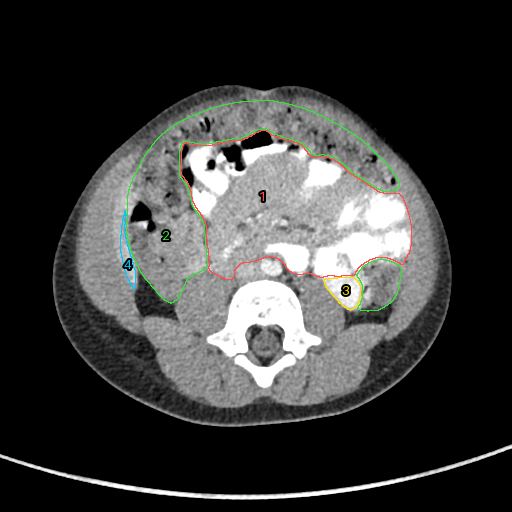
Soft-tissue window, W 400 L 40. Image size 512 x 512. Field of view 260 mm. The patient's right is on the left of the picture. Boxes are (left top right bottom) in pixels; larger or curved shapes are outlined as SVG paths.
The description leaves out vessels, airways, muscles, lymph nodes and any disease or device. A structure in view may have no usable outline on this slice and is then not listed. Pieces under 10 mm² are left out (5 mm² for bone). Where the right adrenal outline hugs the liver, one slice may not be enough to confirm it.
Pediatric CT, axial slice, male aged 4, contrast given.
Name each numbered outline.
1: small intestine
2: large intestine
3: left kidney
4: liver
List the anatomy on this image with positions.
- Liver: outline M125 210L126 215L124 232L133 262V266L135 269L134 288H132L126 276L120 252L121 225Z; 1.5 cm²
- Large intestine: outline M253 100L292 104L337 123L360 138L386 163L397 177L399 186L392 191H382L337 159L323 154L313 155L300 142L264 128L241 138L206 144L184 141L179 149V175L186 183L191 203L204 224L207 266L188 278L179 297L170 303L144 278L130 250L126 222L127 194L132 178L154 141L177 122L209 108Z; outline M381 258L394 262L401 268L397 294L390 303L378 310L367 311L357 309L362 297V285L356 274L361 267L368 262Z; 48.4 cm²
- Small intestine: outline M260 130L301 144L313 157L334 159L380 192L399 193L411 224V246L403 264L386 257H376L362 264L354 275L319 277L310 273H292L280 260L270 256L241 263L232 279L212 273L208 268L205 222L180 172L182 145L185 142L211 145L240 140Z; 61.7 cm²
- Left kidney: outline M337 277H353L359 282L360 297L357 305L353 309H347L339 303L325 286L323 281L325 278Z; 2.3 cm²
- Bones: outline M259 280L279 282L288 287L299 302L304 329L320 339L318 344L310 345L302 357H296L293 364L278 371L267 387L259 385L248 370L236 363L235 355H227L207 340L225 327L228 310L237 291L249 282Z with a hole M253 323L280 325L285 332L283 348L292 353L269 367H259L250 362L242 354L247 350L245 331Z
- Skin surface: outline M225 83L256 86L305 84L346 101L370 120L410 163L433 198L443 221L451 255V293L439 332L423 357L401 380L370 401L343 413L302 421L232 427L179 419L133 399L105 381L78 354L60 323L52 284L54 255L66 219L90 177L111 152L160 111L196 90Z